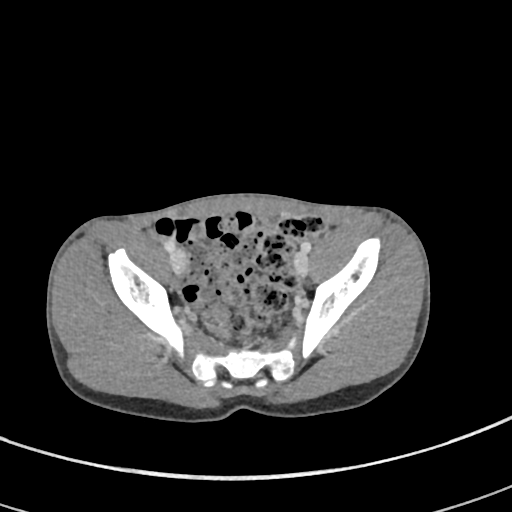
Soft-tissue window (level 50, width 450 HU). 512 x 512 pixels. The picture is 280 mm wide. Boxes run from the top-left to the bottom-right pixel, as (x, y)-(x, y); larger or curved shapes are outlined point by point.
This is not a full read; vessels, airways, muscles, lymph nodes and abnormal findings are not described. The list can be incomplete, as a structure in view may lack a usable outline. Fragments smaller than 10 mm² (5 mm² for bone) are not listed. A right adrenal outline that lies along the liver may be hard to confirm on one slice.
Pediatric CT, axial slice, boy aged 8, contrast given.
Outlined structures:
| Label | Position |
|---|---|
| Small bowel | outline (235, 210) (277, 217) (272, 228) (260, 240) (252, 260) (258, 275) (248, 284) (249, 297) (236, 282) (231, 282) (223, 287) (219, 298) (196, 314) (178, 297) (178, 289) (187, 274) (186, 252) (171, 239) (158, 242) (146, 229) (160, 217) (215, 216) |
| Large bowel | outline (308, 214) (324, 218) (328, 228) (320, 234) (303, 238) (293, 252) (291, 264) (300, 282) (294, 288) (289, 308) (273, 315) (267, 326) (258, 327) (246, 335) (237, 335) (228, 341) (212, 335) (203, 325) (200, 313) (219, 300) (230, 284) (237, 285) (249, 299) (250, 284) (259, 276) (254, 259) (263, 238) (280, 217) |
| Bone | outline (119, 249) (123, 249) (136, 266) (165, 290) (172, 317) (181, 331) (183, 342) (181, 352) (148, 327) (117, 294) (112, 282) (108, 258); outline (283, 350) (289, 351) (293, 360) (293, 368) (284, 379) (277, 379) (273, 375) (272, 367) (268, 364) (262, 366) (249, 377) (236, 377) (225, 366) (217, 363) (213, 369) (215, 374) (213, 382) (207, 385) (194, 374) (192, 368) (198, 355) (222, 358) (231, 352) (239, 353) (248, 351) (266, 354); outline (371, 238) (375, 238) (379, 242) (377, 265) (371, 279) (317, 345) (305, 356) (302, 353) (302, 347) (306, 320) (316, 289) (339, 272) (353, 257) (360, 244) |
| Body surface (skin) | outline (216, 194) (274, 194) (324, 205) (375, 206) (396, 214) (409, 225) (423, 247) (429, 268) (429, 317) (421, 346) (396, 383) (372, 401) (345, 411) (307, 417) (274, 417) (243, 410) (204, 423) (160, 421) (119, 413) (85, 401) (65, 384) (54, 362) (46, 325) (48, 279) (52, 263) (64, 241) (94, 218) (136, 212) (155, 213) |